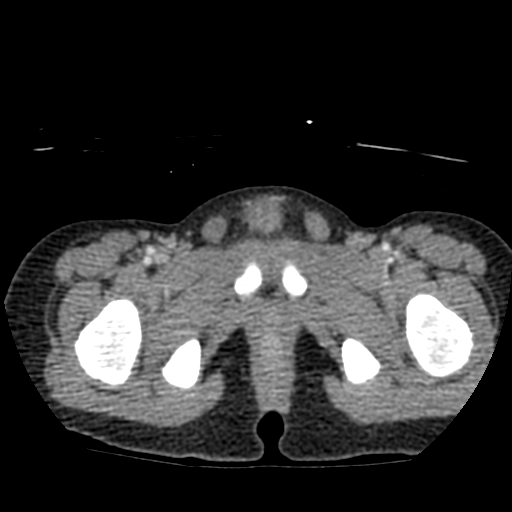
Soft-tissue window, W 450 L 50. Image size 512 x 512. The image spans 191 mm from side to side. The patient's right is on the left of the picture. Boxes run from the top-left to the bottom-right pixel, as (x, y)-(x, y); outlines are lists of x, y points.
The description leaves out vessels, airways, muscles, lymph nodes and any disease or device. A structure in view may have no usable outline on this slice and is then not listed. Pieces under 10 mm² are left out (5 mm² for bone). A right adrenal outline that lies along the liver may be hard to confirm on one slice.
CT, axial slice, 2-year-old male, IV and oral contrast given.
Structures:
Upper right femur: outline (118, 298) (126, 298) (136, 306) (141, 326) (141, 343) (127, 379) (122, 383) (113, 384) (91, 376) (81, 367) (74, 344) (81, 330) (107, 303)
Gonads: (200, 214)-(227, 244); (304, 210)-(329, 242)
Prostate gland: outline (263, 295) (274, 296) (287, 302) (290, 308) (290, 315) (285, 325) (266, 326) (256, 323) (252, 319) (252, 305) (258, 297)
Upper left femur: outline (421, 293) (436, 297) (461, 317) (469, 326) (472, 336) (472, 348) (467, 361) (455, 371) (440, 377) (430, 375) (422, 368) (406, 338) (406, 304) (413, 296)
Remaining bones: outline (191, 339) (195, 339) (200, 347) (200, 368) (198, 371) (199, 372) (197, 379) (193, 385) (188, 388) (181, 388) (168, 382) (162, 373) (162, 369) (175, 351) (181, 345); (234, 263)-(261, 294); (282, 264)-(306, 295); outline (348, 338) (360, 342) (374, 357) (380, 366) (377, 373) (371, 379) (367, 379) (362, 383) (351, 382) (347, 378) (344, 370) (344, 363) (342, 360) (342, 346)
Body surface (skin): outline (251, 186) (286, 186) (303, 190) (365, 222) (380, 222) (416, 211) (460, 214) (477, 220) (510, 241) (511, 271) (506, 303) (510, 302) (510, 307) (489, 359) (456, 414) (422, 448) (402, 455) (330, 462) (299, 461) (272, 448) (253, 459) (236, 463) (160, 457) (119, 449) (77, 433) (57, 416) (42, 396) (22, 359) (4, 307) (7, 287) (30, 249) (54, 230) (74, 222) (91, 219) (171, 220) (215, 196)